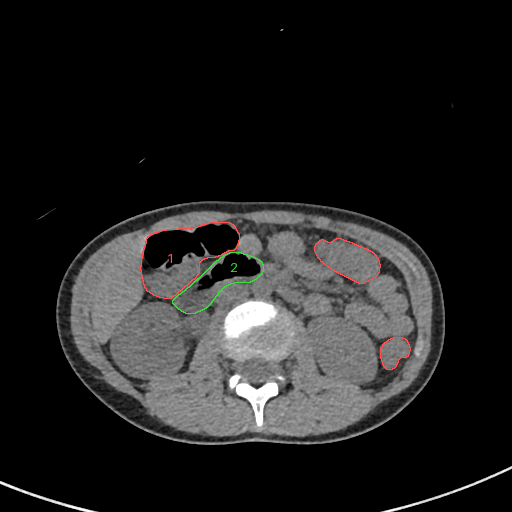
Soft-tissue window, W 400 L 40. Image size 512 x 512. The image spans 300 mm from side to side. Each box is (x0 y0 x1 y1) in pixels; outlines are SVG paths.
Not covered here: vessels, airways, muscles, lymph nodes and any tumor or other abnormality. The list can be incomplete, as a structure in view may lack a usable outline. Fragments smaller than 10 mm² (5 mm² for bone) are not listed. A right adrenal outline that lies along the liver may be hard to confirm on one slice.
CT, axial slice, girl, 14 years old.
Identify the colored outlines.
1: large bowel
2: duodenum
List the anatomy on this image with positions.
- Liver: outline M141 238H144V242L139 259V276L143 295L137 304L115 325L102 344L96 335L91 318V303L96 280L107 260Z
- Right kidney: outline M146 302H165L178 312L186 354L183 364L174 373L144 379L129 376L122 371L110 353L109 344L119 323L133 309Z
- Large bowel: outline M209 222L233 224L239 233L236 248L203 259L199 263V273L196 277L171 298L159 297L147 291L140 270L147 236L161 230L192 228Z; (314 238 380 283); (380 337 410 369)
- Duodenum: outline M229 252H241L259 259L263 264L262 273L250 282H235L225 286L212 302L200 311L185 313L178 309L172 303V300L216 260Z
- Small bowel: (238 233 262 255); outline M283 230L296 232L305 243L303 254L334 274L329 281H312L293 275L303 293L323 292L326 294L333 305L332 313L308 316L300 307L287 302L274 290L265 272L266 263L274 261L268 251V241L273 234Z; outline M383 274L393 277L399 284L397 291L407 298L409 306L405 313L412 319L414 324L413 331L408 335H391L377 338L366 327L344 315L346 304L354 297L361 298L377 308L381 307L368 293L367 285L370 281Z
- Left kidney: outline M327 316H340L351 320L370 337L378 362L377 374L372 380L361 383L336 377L326 372L320 365L307 324L316 318Z
- Bone: (225 301 275 337); outline M235 375L239 376L237 380L239 384L246 383L256 390L270 382H274L277 385L278 392L274 396H270L263 405L261 425H258L256 422V415L252 404L249 400L239 395L236 392L234 386H230V379Z
- Body surface (skin): outline M210 200L302 202L343 208L381 220L419 245L439 279L445 328L441 353L433 373L403 409L381 425L339 441L315 444L249 441L205 445L167 439L135 426L109 408L82 382L64 354L56 323L58 292L71 262L91 240L123 220L165 206Z